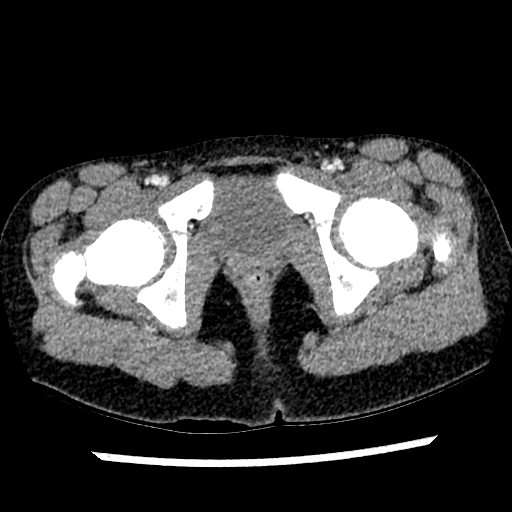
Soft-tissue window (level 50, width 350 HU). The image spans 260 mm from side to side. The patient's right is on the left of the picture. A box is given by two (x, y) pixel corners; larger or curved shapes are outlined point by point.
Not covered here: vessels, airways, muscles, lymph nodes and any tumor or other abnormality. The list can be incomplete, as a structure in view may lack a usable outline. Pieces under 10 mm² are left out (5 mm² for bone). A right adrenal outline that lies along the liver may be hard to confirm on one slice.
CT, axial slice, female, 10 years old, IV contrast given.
Outlined structures:
Right proximal femur: outline (122, 220) (142, 220) (158, 229) (164, 241) (159, 269) (148, 280) (134, 285) (98, 282) (84, 276) (73, 290) (74, 300) (69, 300) (58, 290) (53, 280) (57, 262) (71, 252) (84, 254) (106, 230)
Urinary bladder: outline (230, 176) (261, 177) (272, 183) (288, 216) (288, 238) (282, 246) (260, 255) (244, 255) (225, 248) (214, 239) (209, 221) (216, 187) (221, 180)
Uterus and cervix: (233, 256)-(282, 271)
Rectum: (243, 269)-(268, 302)
Left proximal femur: outline (365, 197) (392, 202) (412, 221) (417, 233) (417, 247) (411, 256) (372, 265) (359, 261) (350, 254) (342, 236) (342, 220) (348, 208); (434, 240)-(450, 261)
Other bones: outline (205, 180) (213, 187) (210, 211) (201, 219) (190, 218) (186, 222) (184, 232) (187, 237) (184, 276) (186, 322) (182, 326) (172, 328) (161, 322) (139, 302) (137, 295) (142, 289) (162, 278) (176, 255) (172, 234) (183, 233) (168, 228) (159, 213) (159, 208); outline (281, 173) (289, 173) (334, 192) (340, 197) (331, 220) (329, 238) (332, 247) (354, 266) (374, 270) (378, 277) (378, 282) (349, 313) (339, 315) (334, 309) (330, 275) (316, 229) (320, 224) (315, 221) (310, 211) (296, 213) (289, 207) (276, 184); (437, 234)-(444, 241)
Outer skin contour: outline (365, 134) (422, 138) (456, 152) (485, 184) (510, 235) (510, 300) (491, 353) (474, 375) (423, 399) (366, 417) (314, 425) (280, 422) (259, 428) (199, 421) (149, 423) (129, 419) (70, 399) (43, 386) (31, 375) (1, 300) (0, 239) (1, 223) (36, 182) (57, 170) (87, 160) (157, 152) (218, 138)